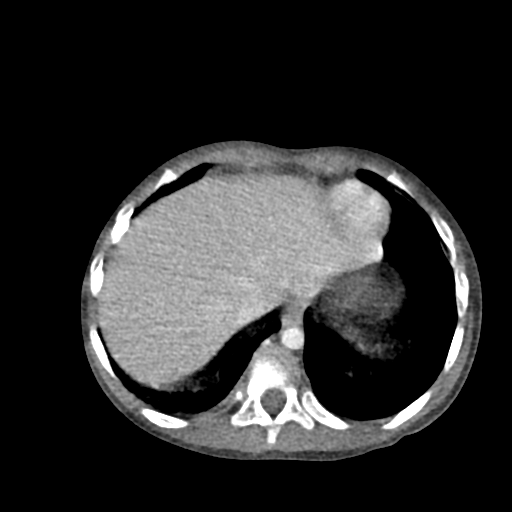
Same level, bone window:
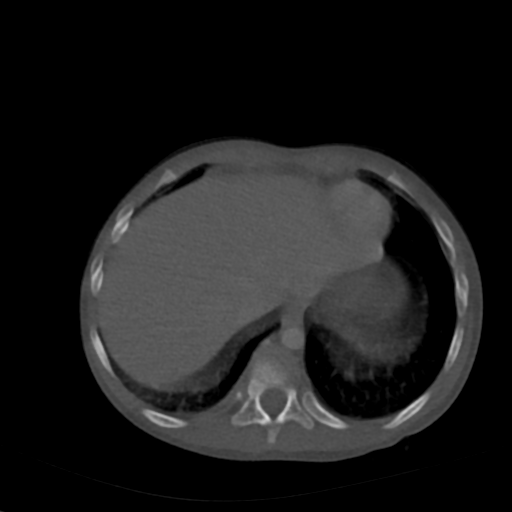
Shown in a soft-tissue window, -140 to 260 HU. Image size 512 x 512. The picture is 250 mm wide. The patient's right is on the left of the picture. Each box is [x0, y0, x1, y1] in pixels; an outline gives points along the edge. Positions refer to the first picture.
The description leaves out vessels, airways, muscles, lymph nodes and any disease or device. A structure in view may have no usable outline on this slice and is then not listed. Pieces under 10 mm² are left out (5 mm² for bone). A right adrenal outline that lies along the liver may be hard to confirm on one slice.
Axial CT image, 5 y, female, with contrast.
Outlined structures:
Spinal canal at [261, 391, 283, 413]. Right lung at outline 273,326 275,328 256,345 235,382 218,401 208,407 192,411 185,408 187,404 186,396 184,395 174,410 168,410 161,407 162,402 165,404 170,402 173,399 172,396 175,394 183,394 187,396 197,395 197,401 200,402 202,400 202,395 205,392 220,383 224,373 230,369 240,347 251,338 261,334 266,329; outline 203,165 206,167 205,170 197,178 180,187 173,190 169,190 175,182 177,182 191,170. Left lung: outline 369,174 379,177 394,194 421,210 434,228 453,278 455,326 443,364 421,394 392,413 362,418 343,415 321,400 306,371 304,350 306,331 312,324 328,330 329,339 325,347 333,354 332,359 342,370 343,377 353,382 356,369 363,364 367,370 362,377 371,380 375,367 381,365 389,373 395,364 410,357 420,340 418,328 424,325 422,322 418,324 412,313 410,286 385,249 394,208 390,195 364,178. Heart at outline 339,177 353,178 365,184 377,192 388,205 389,218 381,252 372,261 362,262 348,255 336,241 326,219 322,202 323,191 329,182. Esophagus: [284, 304, 302, 324]. The liver is at outline 262,173 292,176 318,189 325,224 338,248 354,263 373,270 366,289 341,309 329,307 318,298 281,303 242,325 213,355 173,388 153,387 133,378 110,351 100,320 104,277 120,240 146,210 188,186 215,178. The bones are at [90, 258, 103, 294]; [90, 329, 111, 373]; outline 125,205 129,205 132,209 132,212 129,217 129,224 119,240 113,242 111,238 111,232 119,212; outline 145,409 153,410 161,414 182,420 185,422 185,425 181,427 163,427 158,425 144,415 142,411; [158, 170, 175, 184]; outline 263,359 279,366 285,374 284,385 295,390 297,402 301,407 304,395 309,392 325,410 345,423 346,427 342,429 330,427 313,417 311,418 313,423 311,428 303,426 294,419 271,425 258,423 235,425 232,422 232,417 240,410 248,397 247,389 254,365 258,360 with a hole 275,386 284,390 287,400 284,408 272,420 262,408 259,399 268,387; [268, 428, 277, 443]; outline 426,393 429,393 429,397 415,414 395,427 385,427 401,411; [388, 175, 409, 191]; [433, 218, 455, 257]; [446, 327, 463, 368]; [455, 269, 467, 307]. Skin surface: outline 219,140 256,140 289,147 348,145 372,150 414,173 451,212 469,242 477,265 481,287 481,324 467,377 453,401 436,419 390,445 348,458 328,461 244,460 206,455 164,441 137,426 109,400 86,357 80,322 82,280 94,243 114,209 150,171 183,150.